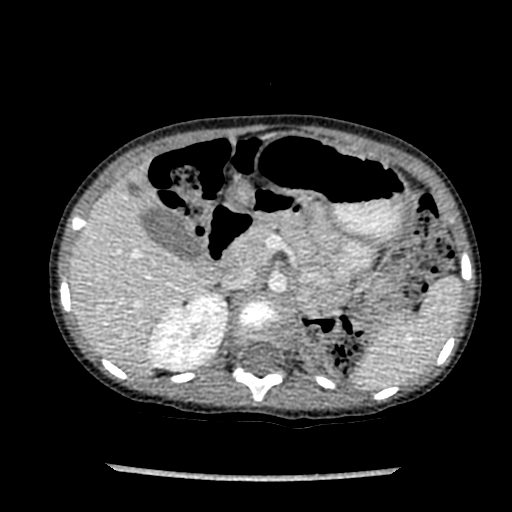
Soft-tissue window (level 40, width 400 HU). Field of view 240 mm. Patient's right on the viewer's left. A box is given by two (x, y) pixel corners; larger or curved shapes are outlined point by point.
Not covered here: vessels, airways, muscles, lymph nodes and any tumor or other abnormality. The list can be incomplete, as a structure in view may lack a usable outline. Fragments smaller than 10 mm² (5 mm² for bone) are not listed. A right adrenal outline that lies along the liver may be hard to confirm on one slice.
Pediatric CT, axial slice, 3-year-old female, IV and oral contrast given.
Structures:
Liver: outline (142, 162) (147, 163) (145, 183) (154, 196) (154, 202) (137, 215) (140, 230) (150, 241) (178, 259) (194, 267) (210, 267) (213, 279) (204, 288) (172, 300) (162, 310) (147, 334) (147, 371) (139, 376) (113, 364) (84, 336) (70, 296) (70, 256) (96, 201) with a hole (130, 178) (146, 189) (142, 198) (135, 199) (129, 195) (126, 183)
Gallbladder: (127, 179)-(146, 198); outline (154, 205) (175, 212) (184, 220) (193, 234) (201, 241) (205, 249) (205, 255) (200, 261) (193, 262) (176, 255) (144, 232) (140, 224) (140, 216) (143, 211)
Large intestine: outline (248, 134) (264, 135) (255, 164) (247, 175) (230, 175) (226, 178) (221, 194) (208, 206) (200, 237) (182, 213) (166, 205) (151, 188) (148, 180) (150, 160) (158, 152) (189, 142); outline (413, 177) (438, 200) (455, 240) (460, 268) (435, 279) (411, 317) (380, 323) (352, 373) (344, 380) (334, 379) (304, 347) (296, 326) (297, 317) (300, 313) (337, 312) (359, 292) (369, 300) (383, 298) (391, 292) (392, 287) (380, 267) (410, 235)
Right kidney: outline (209, 290) (221, 294) (227, 305) (225, 331) (211, 359) (200, 367) (187, 370) (151, 367) (148, 360) (148, 343) (161, 316) (180, 300)
Duodenum: (207, 201)-(255, 265)
Stomach: outline (285, 133) (317, 136) (345, 148) (377, 156) (396, 167) (410, 188) (408, 228) (404, 237) (390, 248) (352, 237) (336, 227) (324, 206) (314, 197) (269, 184) (253, 189) (248, 206) (229, 198) (228, 183) (252, 175) (263, 146)
Pancreas: (238, 226)-(271, 266); (359, 271)-(388, 297)
Spinal canal: (242, 338)-(279, 375)
Small intestine: outline (260, 187) (317, 201) (338, 232) (379, 250) (375, 265) (356, 274) (347, 298) (334, 310) (302, 311) (296, 305) (295, 255) (279, 234) (266, 224) (258, 223) (252, 198)
Spleen: outline (446, 277) (460, 280) (461, 312) (430, 371) (415, 381) (382, 389) (357, 387) (351, 380) (352, 374) (367, 354) (376, 332) (385, 326) (414, 319) (431, 287)
Bones: (60, 282)-(70, 310); (72, 217)-(85, 229); (103, 360)-(126, 378); (172, 372)-(193, 382); outline (237, 369) (241, 369) (244, 372) (250, 373) (259, 379) (262, 379) (269, 374) (275, 373) (281, 377) (281, 381) (277, 384) (272, 385) (264, 393) (260, 400) (256, 400) (253, 397) (250, 388) (244, 383) (236, 380) (234, 372); (241, 301)-(272, 324); (317, 377)-(333, 388); (374, 387)-(397, 399); (437, 338)-(453, 363); (461, 255)-(471, 279)
Skin surface: outline (264, 114) (329, 117) (391, 134) (428, 156) (457, 192) (471, 222) (479, 253) (479, 304) (473, 328) (458, 360) (435, 387) (417, 399) (368, 415) (333, 419) (191, 413) (120, 395) (96, 379) (65, 342) (50, 301) (49, 259) (64, 209) (88, 174) (124, 144) (158, 128) (197, 119)